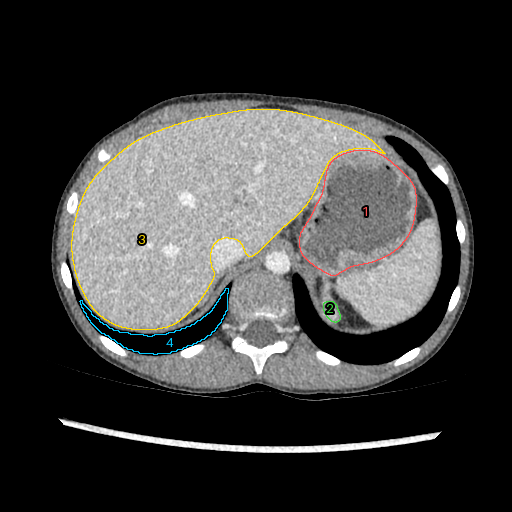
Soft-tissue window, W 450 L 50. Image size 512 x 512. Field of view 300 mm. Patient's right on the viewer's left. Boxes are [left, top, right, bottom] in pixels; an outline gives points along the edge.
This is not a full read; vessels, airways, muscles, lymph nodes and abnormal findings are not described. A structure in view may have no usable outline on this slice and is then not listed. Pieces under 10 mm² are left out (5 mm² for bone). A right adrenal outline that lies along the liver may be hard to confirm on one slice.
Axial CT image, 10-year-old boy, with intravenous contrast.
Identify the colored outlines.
1: stomach
2: left kidney
3: liver
4: right lung
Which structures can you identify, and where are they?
- Spinal canal: [245, 321, 276, 344]
- Right lung: outline 225,288 228,288 227,310 215,330 204,339 170,353 139,353 123,347 101,333 90,322 79,301 82,300 94,316 114,330 151,336 173,332 193,324 212,309
- Left lung: outline 389,137 408,144 447,189 455,212 459,272 439,324 423,342 389,361 353,363 319,347 304,330 296,314 295,275 302,280 319,319 328,328 353,336 367,336 395,328 417,316 432,299 442,275 442,230 434,200 416,170 396,150
- Liver: outline 246,109 286,110 341,124 365,135 385,153 370,148 354,148 335,155 328,162 307,204 254,255 248,256 236,239 219,239 210,253 214,271 211,283 198,303 176,323 157,329 131,329 104,319 89,304 79,285 71,251 76,213 89,183 119,152 152,132 196,118
- Spleen: outline 426,218 434,221 439,242 436,272 426,297 413,312 398,321 386,325 369,322 346,298 337,282 338,277 347,272 373,268 397,253
- Stomach: outline 353,150 370,150 383,155 410,179 416,194 414,220 406,239 390,254 330,275 302,255 299,236 322,193 328,165 337,156
- Right adrenal gland: outline 216,276 218,276 218,280 213,291 208,299 198,308
- Left adrenal gland: outline 323,275 326,276 331,282 339,288 344,300 340,298 334,288 330,289 330,298 326,300 323,299
- Left kidney: [323, 301, 340, 322]
- Bones: [60, 263, 71, 288]; [67, 192, 78, 213]; [98, 150, 110, 161]; [100, 336, 125, 356]; [180, 344, 203, 358]; outline 236,337 240,337 249,345 252,345 259,349 268,345 272,345 278,341 284,341 287,347 282,352 276,352 269,355 264,362 261,372 257,373 252,359 248,355 236,351 232,346 232,342; [255, 311, 276, 318]; [316, 351, 339, 365]; [394, 348, 419, 365]; [432, 165, 448, 183]; [448, 287, 460, 310]; [456, 220, 465, 242]
- Skin surface: outline 213,92 309,98 368,110 407,128 446,160 455,176 471,225 471,273 459,316 444,341 423,363 385,385 357,393 304,395 251,385 222,393 187,394 128,373 105,359 82,336 62,301 52,270 54,221 70,178 97,142 141,112 170,98